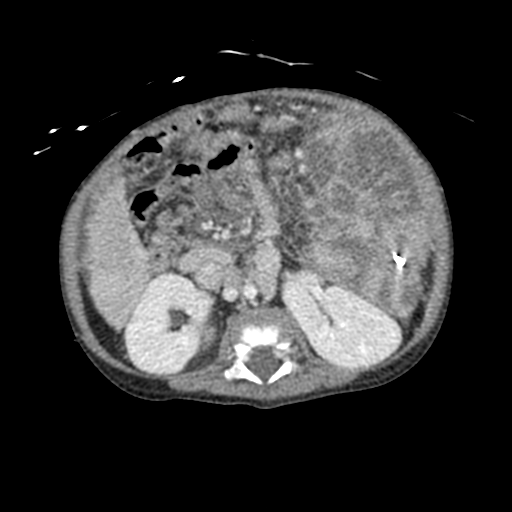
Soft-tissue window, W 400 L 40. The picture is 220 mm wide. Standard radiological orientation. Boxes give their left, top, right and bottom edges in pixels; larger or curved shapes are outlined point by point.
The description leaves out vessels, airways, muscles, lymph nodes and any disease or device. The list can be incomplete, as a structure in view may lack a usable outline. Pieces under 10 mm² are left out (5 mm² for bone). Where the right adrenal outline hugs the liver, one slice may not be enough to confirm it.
Axial CT image, male under 2 years old, contrast-enhanced.
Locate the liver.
Outline (115, 178) (123, 183) (127, 212) (151, 272) (148, 283) (118, 330) (93, 303) (85, 269) (88, 224) (102, 193).
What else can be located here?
- Large intestine: outline (199, 109) (204, 110) (205, 113) (201, 129) (181, 138) (162, 157) (120, 175) (115, 175) (101, 190) (87, 219) (83, 235) (84, 285) (78, 264) (78, 241) (86, 207) (102, 174) (134, 141); outline (228, 104) (246, 104) (249, 105) (251, 110) (256, 114) (261, 116) (291, 120) (297, 123) (298, 127) (286, 132) (263, 133) (260, 131) (259, 126) (255, 123) (217, 123) (216, 119) (219, 113) (220, 106); left=266, top=149, right=293, bottom=174
- Small intestine: outline (231, 127) (237, 127) (248, 135) (276, 134) (279, 137) (277, 147) (270, 153) (259, 155) (258, 160) (263, 178) (279, 205) (281, 233) (264, 237) (240, 253) (215, 246) (210, 239) (197, 236) (189, 241) (189, 249) (178, 258) (174, 270) (153, 275) (148, 252) (128, 208) (126, 185) (121, 177) (161, 160) (179, 142) (194, 134) (203, 130) (220, 132) with a hole (246, 212) (254, 218) (254, 228) (248, 237) (217, 243) (210, 237) (211, 231) (199, 228) (204, 219) (213, 218) (221, 224)
- Right kidney: outline (166, 273) (184, 276) (201, 290) (215, 296) (211, 314) (216, 330) (204, 355) (194, 355) (181, 371) (155, 374) (139, 369) (131, 361) (124, 343) (124, 331) (150, 283)
- Duodenum: outline (211, 248) (220, 248) (229, 252) (234, 257) (233, 261) (231, 263) (224, 263) (218, 260) (211, 259) (195, 270) (188, 273) (183, 272) (178, 267) (181, 258) (185, 254) (192, 251) (205, 250)
- Pancreas: left=190, top=239, right=211, bottom=249
- Spinal canal: left=246, top=346, right=277, bottom=379
- Left kidney: outline (299, 269) (317, 274) (388, 314) (401, 332) (397, 349) (382, 361) (356, 370) (341, 367) (320, 356) (281, 294) (285, 284) (284, 273)
- Spleen: outline (324, 111) (356, 116) (382, 128) (395, 142) (410, 172) (424, 213) (428, 268) (418, 301) (408, 315) (393, 315) (352, 289) (300, 265) (301, 249) (309, 235) (296, 188) (293, 148) (312, 120)
- Bones: outline (252, 327) (258, 328) (260, 330) (270, 327) (272, 329) (277, 330) (275, 342) (252, 346) (245, 354) (246, 358) (242, 360) (242, 363) (246, 368) (260, 380) (260, 383) (252, 381) (245, 377) (232, 376) (228, 378) (225, 375) (225, 372) (232, 368) (238, 359) (235, 346) (237, 344) (244, 344) (247, 346) (249, 344) (242, 339) (243, 331) (246, 328); left=269, top=361, right=292, bottom=382; left=276, top=342, right=289, bottom=351
- Skin surface: outline (284, 86) (340, 92) (371, 104) (408, 134) (435, 170) (451, 218) (453, 277) (445, 316) (434, 340) (412, 367) (386, 383) (290, 405) (268, 408) (189, 400) (151, 400) (128, 393) (110, 381) (89, 359) (79, 345) (66, 314) (59, 280) (58, 241) (70, 198) (86, 175) (113, 147) (158, 115) (223, 94)